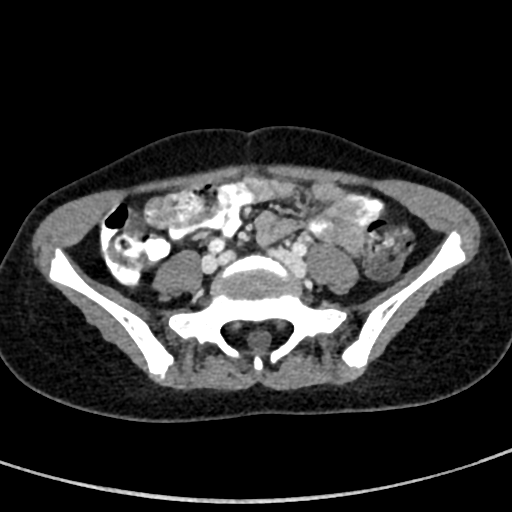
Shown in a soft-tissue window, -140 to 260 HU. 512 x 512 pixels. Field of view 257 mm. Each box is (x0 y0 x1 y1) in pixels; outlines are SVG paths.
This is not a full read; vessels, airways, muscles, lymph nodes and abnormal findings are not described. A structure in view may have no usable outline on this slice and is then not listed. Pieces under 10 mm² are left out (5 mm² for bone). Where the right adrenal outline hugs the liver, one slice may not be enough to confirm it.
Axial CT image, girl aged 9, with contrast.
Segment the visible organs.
Small intestine at outline M249 175L291 183L330 182L351 192L378 198L384 202L385 208L380 216L364 226V243L357 258L337 245L302 230L269 245L257 243L253 219L261 210L308 219L322 209L324 204L317 201L306 187L286 198L244 205L239 210L242 221L230 236L214 228H202L183 237L170 238L169 229L187 228L204 219H213L224 207L218 200L219 186Z. Large intestine at outline M203 180L216 182V200L222 205L220 211L210 219L204 218L185 227L169 226V254L143 271L135 285L127 287L121 284L108 269L102 255L99 224L107 211L124 198L138 208L153 196L168 194Z; outline M376 218L405 224L414 230L417 237L416 245L404 259L400 271L388 281L370 279L358 265L365 243L364 228Z. Bones at outline M56 249L61 251L74 271L88 286L137 316L147 325L152 335L173 358L163 377L149 370L148 363L137 344L122 324L105 308L85 294L54 281L50 277L51 261L55 257Z; outline M220 295L233 300L253 301L291 295L308 308L334 309L345 313V318L330 332L306 335L274 362L271 360V354L282 346L294 331V325L287 319H235L224 323L219 329L220 335L238 353L237 356L227 354L215 342L201 343L195 336L184 338L170 327L169 320L172 316L200 312Z; outline M258 255L276 261L285 270L287 274L284 277H282L272 271L258 268L234 272L228 276L223 277L226 268L234 262L249 256Z; (254 357 262 369); outline M453 231L460 237L459 246L464 253V260L440 272L411 293L398 306L378 334L365 364L359 368L348 365L342 355L359 338L371 312L418 278L433 261Z. The skin surface is at outline M273 125L307 126L338 134L443 176L474 196L510 244V353L473 385L424 405L320 415L263 414L188 423L134 422L81 411L37 393L1 365V253L42 199L128 152L176 132Z.